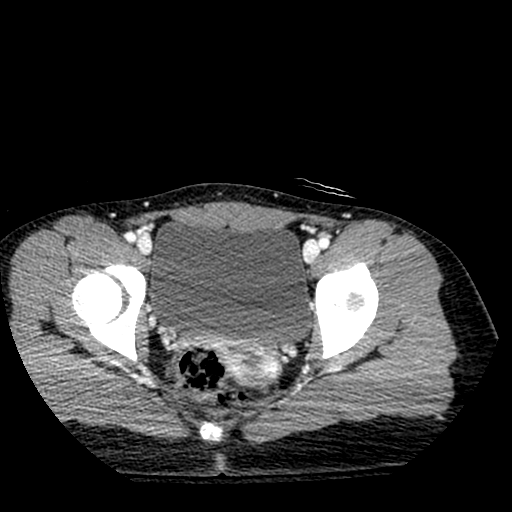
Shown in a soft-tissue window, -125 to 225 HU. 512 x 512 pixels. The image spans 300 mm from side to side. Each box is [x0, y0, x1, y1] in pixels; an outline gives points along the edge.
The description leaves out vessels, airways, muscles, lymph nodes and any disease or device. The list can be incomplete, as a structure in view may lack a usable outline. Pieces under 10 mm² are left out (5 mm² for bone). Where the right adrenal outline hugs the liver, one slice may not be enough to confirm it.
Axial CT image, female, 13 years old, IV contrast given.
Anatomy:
Bladder: outline 170,221 211,232 224,230 248,234 262,230 286,230 294,234 299,243 307,302 311,310 310,332 295,341 267,344 253,337 216,332 180,337 173,325 159,322 150,303 150,278 158,229; area 56.3 cm². The rectum is at outline 199,344 212,346 220,353 230,381 252,393 260,403 257,407 229,417 209,420 180,396 168,378 167,362 181,350; area 14.5 cm². Uterus with cervix at outline 209,334 253,339 269,349 276,350 282,364 280,375 266,389 250,389 238,384 228,375 224,358 213,345 198,343 179,349 176,343 178,339; area 10.1 cm². The head of the right femur is at [71, 272, 122, 324]; area 7.2 cm². Head of the left femur: [345, 289, 367, 313]; area 1.6 cm². Remaining bones: outline 117,264 134,267 145,281 145,293 134,329 134,346 137,356 135,360 96,339 87,325 89,323 95,325 108,324 116,318 122,308 123,295 121,288 105,271 108,266; [200, 423, 221, 439]; outline 360,262 365,264 378,292 375,316 363,336 351,347 334,356 324,358 315,307 318,282 329,273 347,269 with a hole 352,288 361,289 368,296 368,305 359,314 349,312 344,305 344,294. Body surface (skin): outline 201,182 250,184 322,202 382,210 432,234 462,262 491,317 497,339 484,371 461,408 445,428 406,463 385,475 322,481 135,481 85,447 48,406 20,356 8,322 1,289 1,239 20,225 62,208 137,199.